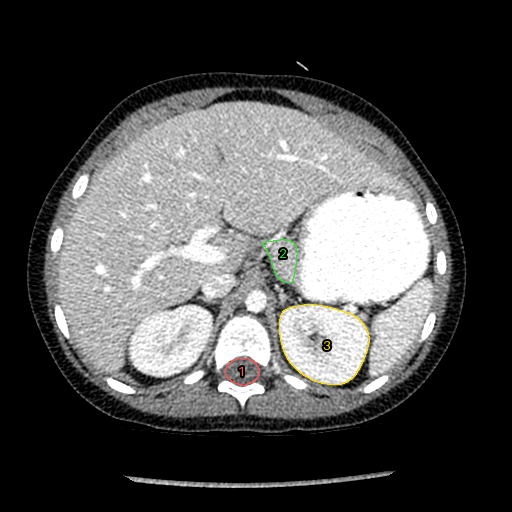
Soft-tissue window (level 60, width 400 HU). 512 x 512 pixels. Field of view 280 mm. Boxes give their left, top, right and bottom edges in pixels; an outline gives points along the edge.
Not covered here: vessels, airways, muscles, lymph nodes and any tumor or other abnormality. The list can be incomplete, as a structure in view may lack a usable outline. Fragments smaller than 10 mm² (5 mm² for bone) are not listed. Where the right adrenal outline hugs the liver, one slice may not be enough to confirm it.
CT, axial slice, male, 5 years old, IV and oral contrast given.
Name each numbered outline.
1: spinal canal
2: pancreas
3: left kidney
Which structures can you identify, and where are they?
[{"structure": "spinal canal", "location": ["outline (236, 358) (248, 358) (256, 363) (259, 368) (259, 375) (254, 381) (245, 385) (241, 385) (234, 383) (228, 379) (225, 374) (226, 366) (229, 362)"]},
{"structure": "liver", "location": ["outline (240, 101) (279, 106) (309, 117) (370, 158) (407, 192) (362, 184) (323, 195) (275, 232) (255, 237) (235, 272) (207, 275) (185, 301) (143, 315) (127, 336) (124, 364) (113, 371) (97, 369) (80, 354) (71, 339) (60, 294) (61, 251) (76, 208) (108, 162) (154, 126) (183, 112)"]},
{"structure": "spleen", "location": ["outline (426, 279) (432, 283) (433, 291) (421, 327) (395, 364) (387, 371) (372, 376) (369, 372) (369, 359) (375, 317)"]},
{"structure": "stomach", "location": ["outline (357, 188) (393, 192) (418, 210) (431, 244) (425, 271) (407, 291) (385, 303) (364, 305) (310, 301) (296, 288) (304, 216) (311, 206) (325, 198)"]},
{"structure": "pancreas", "location": ["outline (280, 239) (290, 240) (296, 246) (296, 265) (292, 282) (282, 281) (276, 276) (270, 257) (265, 247) (262, 245) (262, 242)"]},
{"structure": "left adrenal gland", "location": ["left=278, top=290, right=294, bottom=306"]},
{"structure": "right kidney", "location": ["outline (186, 304) (204, 308) (212, 317) (210, 335) (198, 359) (191, 367) (168, 376) (152, 376) (138, 370) (129, 356) (130, 340) (137, 325) (156, 312) (174, 310)"]},
{"structure": "left kidney", "location": ["outline (304, 304) (342, 310) (364, 324) (369, 336) (367, 350) (356, 374) (348, 381) (341, 384) (314, 381) (300, 373) (287, 359) (279, 334) (280, 315) (289, 307)"]},
{"structure": "bones", "location": ["left=50, top=228, right=63, bottom=251", "left=55, top=306, right=68, bottom=336", "left=72, top=175, right=87, bottom=198", "left=107, top=378, right=134, bottom=393", "left=185, top=371, right=202, bottom=384", "outline (245, 316) (257, 321) (267, 334) (270, 348) (267, 364) (263, 365) (248, 355) (239, 355) (219, 368) (216, 365) (215, 354) (213, 352) (216, 349) (222, 330) (230, 320) (235, 317) (241, 318)", "outline (224, 381) (231, 382) (240, 387) (252, 383) (257, 383) (261, 385) (264, 390) (262, 393) (250, 395) (242, 405) (235, 396) (224, 391) (222, 392) (218, 389) (218, 386)", "left=285, top=375, right=306, bottom=389", "left=364, top=375, right=387, bottom=392", "left=421, top=313, right=435, bottom=339", "left=426, top=203, right=436, bottom=223", "left=436, top=251, right=446, bottom=273"]},
{"structure": "skin surface", "location": ["outline (202, 72) (303, 75) (353, 92) (374, 105) (398, 127) (447, 198) (457, 220) (465, 254) (465, 291) (459, 320) (447, 349) (431, 374) (406, 400) (384, 415) (354, 427) (325, 432) (296, 431) (276, 435) (226, 431) (168, 433) (115, 419) (92, 406) (65, 379) (48, 351) (32, 313) (27, 287) (30, 238) (47, 193) (83, 142) (120, 101) (154, 82)"]}]